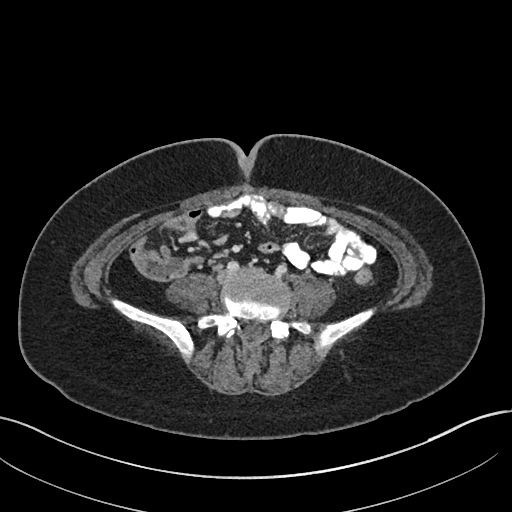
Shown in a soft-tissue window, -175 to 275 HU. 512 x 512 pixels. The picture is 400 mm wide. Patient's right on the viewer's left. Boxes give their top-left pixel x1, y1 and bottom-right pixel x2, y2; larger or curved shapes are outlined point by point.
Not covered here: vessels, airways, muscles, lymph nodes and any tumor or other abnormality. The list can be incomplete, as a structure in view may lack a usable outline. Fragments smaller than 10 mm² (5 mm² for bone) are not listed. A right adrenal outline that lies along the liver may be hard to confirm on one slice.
Axial CT image, 16-year-old male, contrast given.
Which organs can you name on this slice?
Small bowel and large bowel.
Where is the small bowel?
Outline [144, 235, 147, 235, 144, 245, 147, 250, 158, 250, 159, 247, 164, 244, 167, 246, 173, 257, 185, 258, 189, 264, 186, 274, 175, 279, 155, 281, 139, 272, 129, 255, 128, 249, 132, 243]; outline [192, 208, 201, 208, 203, 211, 201, 216, 195, 223, 199, 236, 197, 239, 193, 241, 179, 242, 178, 239, 184, 234, 184, 232, 180, 230, 168, 229, 163, 225, 168, 220, 175, 218]; outline [250, 193, 287, 206, 309, 208, 333, 217, 375, 249, 375, 261, 372, 264, 365, 263, 343, 277, 321, 274, 310, 266, 300, 269, 279, 250, 263, 253, 257, 247, 267, 241, 280, 245, 297, 242, 309, 255, 311, 262, 328, 260, 328, 250, 335, 242, 336, 236, 326, 233, 326, 225, 288, 224, 274, 215, 268, 223, 267, 231, 247, 207, 232, 218, 211, 217, 206, 210]; x1=213 y1=234 x2=227 y2=245; area 45.6 cm².
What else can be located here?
Large bowel: x1=190 y1=256 x2=203 y2=263; x1=354 y1=267 x2=372 y2=284; area 2.0 cm²
Bone: outline [115, 300, 127, 304, 147, 314, 179, 322, 189, 334, 192, 343, 192, 349, 189, 353, 183, 352, 175, 342, 160, 329, 151, 324, 133, 319, 125, 314, 115, 306, 113, 302]; outline [226, 297, 233, 302, 254, 302, 260, 305, 277, 308, 279, 312, 274, 318, 289, 325, 287, 329, 287, 335, 281, 338, 274, 337, 272, 335, 270, 325, 275, 319, 261, 319, 258, 316, 233, 316, 232, 317, 236, 321, 236, 326, 232, 329, 233, 333, 228, 337, 226, 332, 223, 334, 218, 332, 218, 325, 216, 323, 209, 323, 206, 327, 201, 327, 198, 323, 204, 317, 214, 315, 225, 316, 229, 313, 225, 302]; x1=291 y1=322 x2=309 y2=333; outline [368, 311, 371, 311, 371, 313, 365, 320, 352, 327, 330, 343, 323, 346, 320, 344, 320, 336, 329, 325, 337, 324, 358, 314, 365, 313]
Body surface (skin): outline [274, 134, 324, 138, 380, 158, 426, 186, 455, 217, 479, 265, 485, 307, 477, 348, 465, 368, 450, 383, 426, 399, 358, 427, 323, 435, 305, 434, 267, 441, 222, 441, 164, 433, 95, 413, 73, 403, 30, 368, 18, 339, 18, 302, 24, 270, 42, 229, 75, 192, 107, 170, 153, 148, 197, 138, 221, 138, 241, 148, 250, 148]